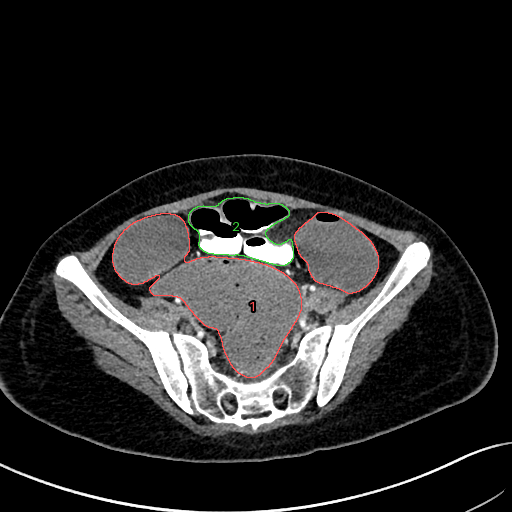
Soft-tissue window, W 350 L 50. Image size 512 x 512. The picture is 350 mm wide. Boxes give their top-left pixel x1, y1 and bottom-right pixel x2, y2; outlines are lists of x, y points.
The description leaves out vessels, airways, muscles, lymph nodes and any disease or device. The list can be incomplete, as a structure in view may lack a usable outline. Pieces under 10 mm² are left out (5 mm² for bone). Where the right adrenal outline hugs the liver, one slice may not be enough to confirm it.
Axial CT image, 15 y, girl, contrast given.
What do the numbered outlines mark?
1: large bowel
2: small bowel
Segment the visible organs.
Large bowel at outline [160, 213, 175, 214, 184, 221, 189, 238, 189, 251, 184, 257, 186, 262, 208, 256, 245, 259, 271, 266, 296, 284, 301, 297, 299, 315, 274, 359, 259, 375, 246, 377, 238, 373, 224, 352, 218, 331, 204, 325, 179, 297, 153, 295, 149, 287, 158, 275, 143, 283, 131, 284, 115, 271, 112, 253, 119, 235, 133, 222]; outline [317, 212, 328, 212, 341, 217, 361, 231, 373, 244, 378, 255, 378, 268, 372, 280, 359, 291, 347, 293, 315, 281, 307, 263, 298, 253, 294, 234]. Small bowel: outline [233, 197, 248, 198, 266, 204, 279, 203, 289, 210, 289, 215, 268, 228, 265, 234, 276, 244, 291, 239, 293, 258, 290, 262, 276, 265, 243, 255, 207, 253, 199, 247, 199, 234, 188, 222, 189, 212, 197, 206, 215, 206, 222, 200]. The bone is at outline [69, 256, 74, 256, 77, 259, 105, 298, 123, 316, 142, 329, 167, 332, 177, 355, 179, 368, 187, 382, 185, 392, 192, 413, 182, 409, 167, 392, 149, 348, 128, 329, 101, 311, 72, 281, 56, 273, 58, 264]; outline [323, 326, 329, 326, 330, 332, 313, 380, 313, 392, 298, 411, 286, 413, 254, 429, 250, 423, 243, 426, 230, 422, 218, 423, 197, 409, 192, 385, 174, 341, 175, 333, 189, 335, 202, 343, 214, 372, 248, 385, 266, 380, 281, 368, 288, 367, 296, 357, 302, 339] with a hole [284, 386, 289, 398, 287, 409, 280, 411, 272, 404, 271, 393] with a hole [225, 391, 234, 393, 238, 399, 238, 409, 233, 416, 226, 415, 219, 406, 219, 397] with a hole [255, 399, 261, 405, 266, 404, 264, 408, 269, 409, 271, 414, 243, 420, 240, 416, 246, 411, 241, 407]; outline [418, 242, 425, 244, 429, 251, 426, 264, 360, 328, 353, 341, 338, 388, 327, 402, 320, 406, 317, 402, 320, 370, 328, 355, 328, 347, 335, 327, 340, 324, 347, 325, 372, 303, 383, 289, 406, 249]. Body surface (skin): outline [238, 154, 282, 156, 338, 170, 388, 192, 433, 220, 475, 273, 493, 314, 497, 358, 484, 386, 460, 403, 359, 443, 297, 457, 247, 463, 190, 463, 122, 453, 47, 425, 3, 395, 0, 391, 1, 310, 41, 245, 78, 214, 144, 174, 188, 160].